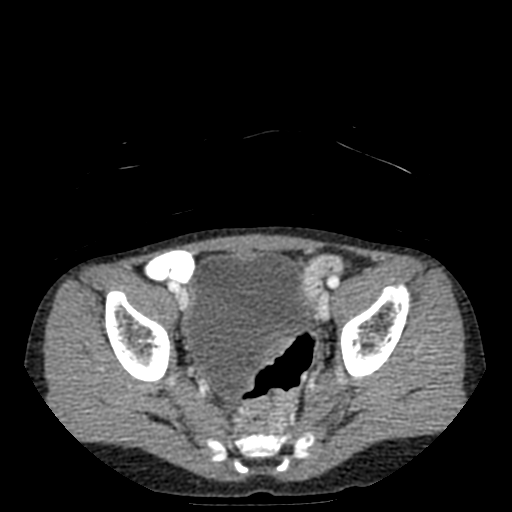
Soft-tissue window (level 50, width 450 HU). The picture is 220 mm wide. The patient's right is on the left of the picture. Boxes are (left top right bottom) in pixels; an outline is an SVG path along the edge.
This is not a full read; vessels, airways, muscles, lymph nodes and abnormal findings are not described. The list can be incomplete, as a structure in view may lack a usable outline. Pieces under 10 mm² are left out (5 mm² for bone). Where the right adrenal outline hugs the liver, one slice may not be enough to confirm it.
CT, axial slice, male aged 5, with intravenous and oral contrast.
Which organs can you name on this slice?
Small bowel, bladder, large bowel and rectum.
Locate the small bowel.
At (144 250 195 283).
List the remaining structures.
- Bladder: outline M248 254H278L293 262L300 289L302 321L271 341L249 373L227 384L208 377L196 361L186 336V313L196 273L205 260Z
- Large bowel: outline M323 253L340 256L343 265L339 271L326 277L322 284L315 309L320 350L307 380L296 395L272 393L235 403V392L268 351L278 341L305 324L301 270L309 258Z
- Rectum: (233 396 290 433)
- Bone: outline M111 291L122 292L128 303L141 316L160 327L167 335L170 346L168 362L159 379L154 381L138 379L126 370L117 358L105 325L106 300Z; (208 440 225 460); (234 462 247 473); (236 434 286 456); (277 459 288 471); (296 434 313 457); outline M400 285L408 293V310L394 348L387 359L370 374L353 376L347 370L342 356V329L351 319L368 309L382 294L384 288L388 286L396 288Z
- Body surface (skin): outline M236 226L311 227L408 246L437 260L459 283L479 328L483 347L481 373L469 396L446 426L402 465L370 483L315 496L202 498L175 495L148 487L109 465L84 445L46 402L28 369L26 349L32 322L42 299L65 272L97 256L189 232Z